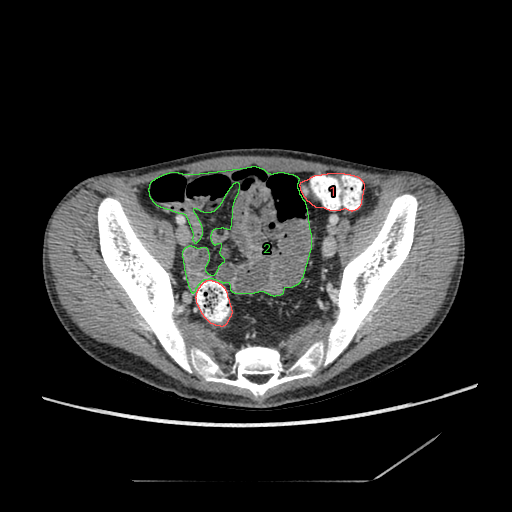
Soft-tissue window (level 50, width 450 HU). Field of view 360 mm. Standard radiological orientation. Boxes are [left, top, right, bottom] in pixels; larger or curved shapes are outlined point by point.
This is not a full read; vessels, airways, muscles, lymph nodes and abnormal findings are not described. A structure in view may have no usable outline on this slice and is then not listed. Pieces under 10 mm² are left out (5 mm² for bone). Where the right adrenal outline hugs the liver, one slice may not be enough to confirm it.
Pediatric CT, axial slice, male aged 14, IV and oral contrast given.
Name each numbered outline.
1: large intestine
2: small intestine
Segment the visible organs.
Small intestine: outline 251,166 271,174 284,172 299,178 297,187 306,204 311,233 311,249 303,277 298,284 285,287 282,294 275,296 263,291 234,293 228,282 212,278 204,279 192,293 186,279 182,251 189,245 206,247 209,260 205,270 211,275 216,272 224,259 219,253 221,244 214,245 210,235 215,228 230,228 239,184 232,185 214,211 193,209 202,227 202,235 196,243 192,240 193,233 186,216 156,205 149,196 149,184 169,172 198,174. Large intestine at [195, 280, 232, 326]; [299, 173, 364, 211]. Skeleton at outline 107,198 119,202 137,238 170,278 174,301 171,315 183,340 190,372 168,353 103,260 98,210; outline 320,342 323,347 321,360 321,354 315,349 309,355 312,358 310,362 315,366 310,375 268,388 261,395 255,395 247,388 223,382 208,381 190,362 192,351 199,350 218,367 215,373 208,375 210,377 235,381 238,378 239,365 236,362 235,355 248,347 268,348 275,350 279,354 281,370 277,378 281,379 305,373 307,371 299,365 291,368 314,344 with a hole 243,373 272,373 273,375 265,384 258,385 249,382 242,375; outline 404,195 414,197 417,202 413,239 408,254 384,286 373,308 360,319 359,327 347,345 330,362 324,364 330,332 340,312 337,298 343,271 371,244 382,228 394,200. Outer skin contour at outline 242,148 295,150 391,171 415,172 432,180 447,195 463,228 463,268 449,311 433,335 416,352 369,381 269,411 247,411 184,399 156,389 102,365 75,342 54,311 42,269 44,233 62,198 80,182 100,174 161,164 205,152.